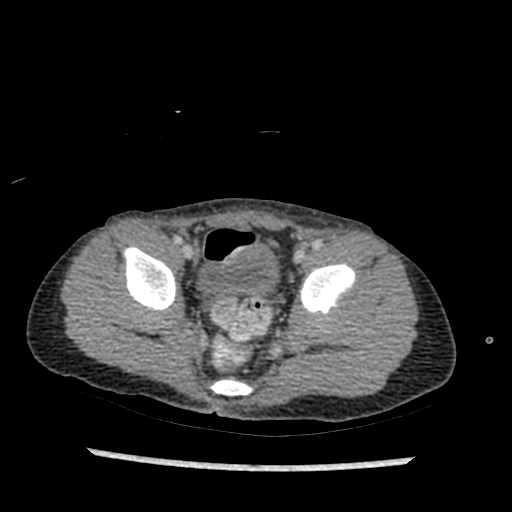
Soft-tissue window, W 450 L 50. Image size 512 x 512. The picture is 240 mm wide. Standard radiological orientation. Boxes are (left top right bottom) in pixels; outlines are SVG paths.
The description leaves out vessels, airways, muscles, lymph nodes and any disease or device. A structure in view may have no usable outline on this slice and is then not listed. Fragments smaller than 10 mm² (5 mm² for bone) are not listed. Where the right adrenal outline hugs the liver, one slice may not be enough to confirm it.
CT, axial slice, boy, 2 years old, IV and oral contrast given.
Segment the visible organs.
Urinary bladder: outline M257 242H263L270 246L279 263V278L272 292L207 296L199 291L197 279L204 263L227 262L245 247Z
Rectum: outline M215 333H219L236 343L253 344L255 347L253 356L246 363L234 371L229 373H221L217 371L213 366L210 357V341Z
Bones: outline M131 247H135L160 261L172 273L175 294L173 301L167 307L163 309L148 307L134 299L130 294L126 285L127 259L125 252Z; outline M220 380H233L240 382L248 386L251 390L249 393L244 395H229L224 393H217L213 390L211 386Z; outline M340 264H344L351 269L354 273L353 280L349 286L337 294L333 304L325 313L320 310L310 311L304 306L301 300V291L308 276L313 271L322 267Z
Skin surface: outline M221 198L276 200L343 216L364 224L402 252L432 284L451 327L455 361L444 383L395 409L352 421L244 422L186 411L144 397L104 391L56 374L36 359L26 333L30 306L42 280L71 244L123 212L169 208Z